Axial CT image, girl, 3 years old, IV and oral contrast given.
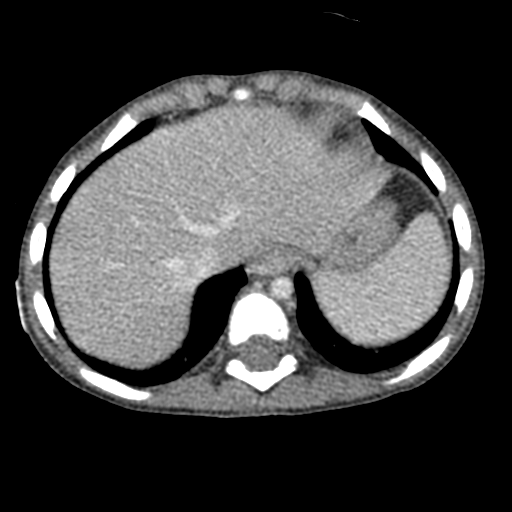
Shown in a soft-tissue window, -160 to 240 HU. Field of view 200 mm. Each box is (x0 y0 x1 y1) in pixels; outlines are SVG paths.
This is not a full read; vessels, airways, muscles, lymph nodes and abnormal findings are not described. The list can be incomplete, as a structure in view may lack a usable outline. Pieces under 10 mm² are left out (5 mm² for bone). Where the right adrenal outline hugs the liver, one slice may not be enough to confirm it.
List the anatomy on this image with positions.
[{"structure": "spinal canal", "location": ["outline M254 339L268 340L274 344L277 349V355L275 360L267 368L257 369L252 367L243 360V348L248 342Z"]},
{"structure": "right lung", "location": ["outline M145 121L149 122V130L137 139L119 148L100 161L80 181L68 197L62 209L59 211L58 208L60 201L68 191L74 180L99 157L107 152L139 124Z", "outline M232 270L237 272V291L229 306L223 329L211 347L174 379L147 385L129 383L95 369L88 362V359H94L131 372H147L161 366L186 342L192 326L194 302L199 288L207 280Z"]},
{"structure": "left lung", "location": ["outline M297 274L302 275L309 283L317 309L332 330L351 345L376 354L408 339L434 318L448 295L455 274L457 285L447 316L430 342L399 363L375 371L359 372L344 369L327 359L303 333L297 317L298 294L294 283Z", "outline M365 122H368L373 125L402 148L421 167L425 173L427 180H424L411 169L388 159L380 153L375 148L372 142V139L364 124Z"]},
{"structure": "liver", "location": ["outline M240 103L273 106L295 115L344 164L381 168L389 174L388 179L339 231L320 257L284 243L266 242L237 263L204 278L193 292L181 341L159 362L144 368L126 367L80 348L62 322L50 279L52 242L70 200L99 166L127 146L210 108Z"]},
{"structure": "spleen", "location": ["outline M424 212L435 216L447 251L448 279L439 304L426 321L397 340L384 344H361L347 339L326 317L313 289L312 278L317 274H352L366 268L383 256L413 220Z"]},
{"structure": "stomach", "location": ["outline M382 200H390L397 208V235L386 249L365 265L348 270L295 267L281 272L266 271L260 266L261 255L270 247H285L315 258L324 256L341 232L362 211Z"]},
{"structure": "skeleton", "location": ["(29 223 45 262)", "(33 293 54 337)", "(50 166 74 200)", "outline M82 370H87L115 380L133 390L139 392H146L148 395L143 399H130L122 397L88 381L83 376Z", "(102 114 135 149)", "outline M288 355L292 356L296 361L293 365L294 369L264 390H261L250 383L237 378L229 373L226 369L232 360H237L249 372L273 371L279 365L281 360Z", "outline M252 293L264 295L279 307L285 318L288 330L285 338L276 339L265 333H253L244 341L236 344L230 341L229 333L234 309L242 298Z", "(234 89 249 100)", "(358 102 389 133)", "outline M443 338L448 339L447 344L439 356L431 363L406 378H402L393 382L392 381L401 376L418 356Z", "(422 154 445 189)", "(453 205 470 248)", "(456 269 472 310)"]},
{"structure": "outer skin contour", "location": ["outline M262 70H297L354 86L374 96L406 120L447 161L471 203L483 248L481 299L465 340L440 370L415 387L369 403L303 415H168L117 405L77 387L57 373L38 352L22 324L16 297L18 264L26 228L54 168L85 134L105 118L161 84L196 74L232 75Z"]}]